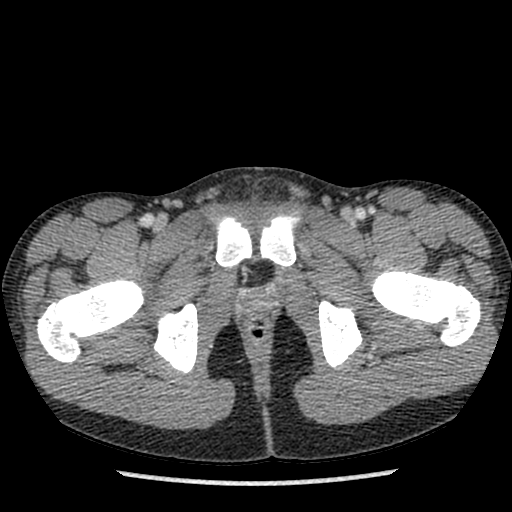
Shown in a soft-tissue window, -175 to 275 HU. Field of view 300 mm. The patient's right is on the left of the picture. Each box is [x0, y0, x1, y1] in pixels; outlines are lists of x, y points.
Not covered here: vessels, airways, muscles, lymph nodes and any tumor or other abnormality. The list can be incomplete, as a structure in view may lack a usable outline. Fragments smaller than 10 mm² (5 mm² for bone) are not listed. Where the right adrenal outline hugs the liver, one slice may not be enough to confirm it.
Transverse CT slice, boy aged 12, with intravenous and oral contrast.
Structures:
Rectum: outline 249,316 264,316 268,318 270,321 269,339 266,346 262,350 252,348 246,341 243,330 243,324 245,319; 2.8 cm². The prostate is at outline 256,287 267,288 271,292 273,298 273,308 267,313 249,313 242,309 242,292 248,288; 2.7 cm². Right proximal femur at outline 120,280 134,283 141,289 143,302 139,308 120,323 97,333 77,337 75,339 80,353 73,361 65,362 53,357 41,343 37,332 38,320 49,305 95,286; 16.7 cm². Left proximal femur: outline 392,271 406,272 463,287 478,301 480,310 479,319 470,337 457,346 447,346 440,338 449,324 448,316 440,321 431,322 402,315 384,306 375,297 373,284 380,275; 16.0 cm². Other bones at outline 188,304 193,305 196,309 197,352 193,366 189,371 184,372 173,367 156,351 154,345 158,336 158,326 161,319 167,314 179,312; outline 226,218 231,218 238,222 247,231 251,241 251,254 248,257 241,259 234,265 229,266 221,265 216,259 219,227 221,222; outline 280,216 293,219 291,223 291,234 295,252 295,260 290,265 281,265 267,257 264,257 260,251 260,239 263,230 271,224 273,219; outline 322,302 327,302 338,308 348,309 353,315 361,336 359,345 341,364 336,366 332,366 327,362 322,350 318,318 318,311. Skin surface at outline 247,166 288,168 343,186 363,186 397,179 432,182 463,194 488,216 510,248 510,298 481,376 445,425 385,451 337,461 271,460 250,465 194,465 145,457 92,441 68,428 52,410 20,355 1,298 1,271 26,228 50,207 83,194 163,194 214,172.